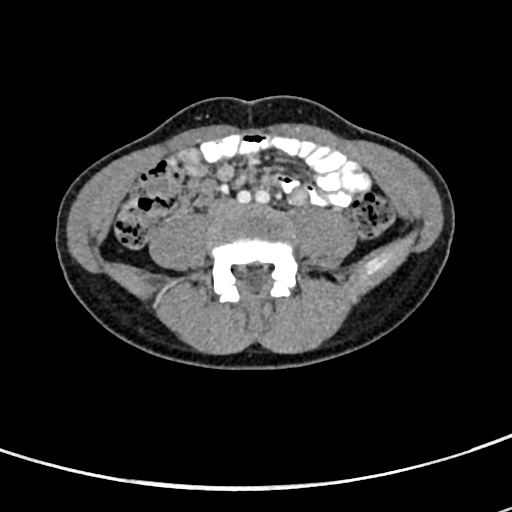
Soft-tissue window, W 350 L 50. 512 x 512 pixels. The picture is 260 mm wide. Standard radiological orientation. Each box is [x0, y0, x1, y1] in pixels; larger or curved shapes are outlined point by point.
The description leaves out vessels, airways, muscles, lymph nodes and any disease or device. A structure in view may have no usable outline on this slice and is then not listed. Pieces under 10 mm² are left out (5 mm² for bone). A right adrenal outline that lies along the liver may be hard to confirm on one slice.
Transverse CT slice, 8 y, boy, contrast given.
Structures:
Large intestine: outline 160,158 185,174 185,185 178,198 180,207 174,214 159,222 154,234 145,245 133,249 123,245 117,239 113,222 134,181; [342, 191, 396, 240]. Small intestine: outline 245,133 288,136 333,148 365,170 371,187 355,194 342,208 296,204 286,193 262,183 260,178 265,174 285,172 306,182 312,178 310,167 295,155 269,147 257,157 233,157 230,162 233,176 218,186 213,198 196,211 179,215 187,174 169,163 166,157 206,142. The skeleton is at outline 241,240 279,242 290,247 291,255 296,264 296,272 295,283 288,288 289,294 287,296 273,296 271,294 276,281 271,275 275,265 256,259 241,264 233,263 230,266 230,271 235,278 233,285 239,298 236,301 220,301 221,295 214,290 213,268 215,259 212,251 220,246. Outer skin contour: outline 278,95 312,100 364,128 392,138 422,155 440,173 453,204 453,238 443,270 426,298 397,327 369,345 340,357 295,368 222,370 198,367 157,357 116,337 77,300 59,264 56,220 69,186 94,162 195,102 214,97.